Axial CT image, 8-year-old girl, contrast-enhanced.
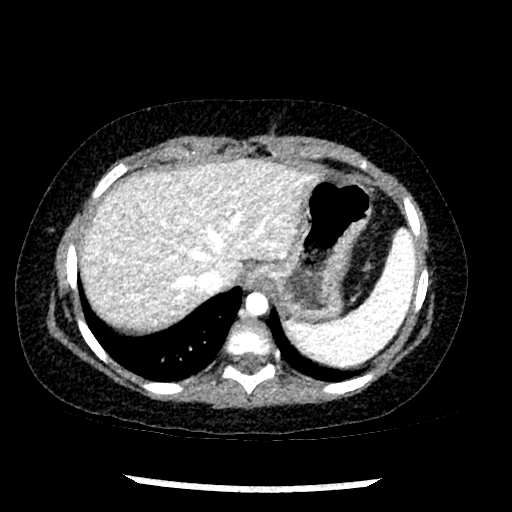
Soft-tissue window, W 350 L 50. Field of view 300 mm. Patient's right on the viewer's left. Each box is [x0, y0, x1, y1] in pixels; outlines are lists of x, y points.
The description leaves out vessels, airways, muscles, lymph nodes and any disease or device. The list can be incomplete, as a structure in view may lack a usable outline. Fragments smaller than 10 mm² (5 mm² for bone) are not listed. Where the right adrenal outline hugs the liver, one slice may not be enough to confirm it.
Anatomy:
Liver: outline 242,157 263,158 323,173 305,195 297,232 287,256 277,260 244,259 241,271 225,287 176,322 159,330 130,334 105,322 86,296 80,274 79,251 82,238 109,191 135,174; 96.4 cm²
Right lung: outline 235,288 240,290 241,300 212,359 195,371 185,367 179,370 174,368 169,379 154,379 124,366 98,340 89,325 88,318 91,318 116,338 145,338 170,329 211,298; 20.0 cm²
Esophagus: [241, 260, 271, 291]; 2.8 cm²
Left lung: outline 273,313 277,318 279,330 283,337 283,340 291,350 291,353 302,360 306,366 309,366 307,370 302,370 295,367 288,362 283,355 276,342 276,339 272,332 272,328 270,326 270,320; 2.0 cm²
Stomach: outline 326,176 343,177 367,186 371,191 371,209 349,252 348,269 340,282 342,305 339,315 328,321 305,322 293,316 276,299 270,262 283,261 290,255 307,195 312,186; 31.3 cm²
Spleen: outline 401,228 405,228 411,237 415,271 409,307 395,334 378,352 355,365 326,365 302,353 288,337 284,322 321,324 341,318 361,306 378,283 394,237; 24.7 cm²
Bones: [66, 246, 77, 287]; outline 80,321 85,324 102,348 105,354 105,360 101,359 85,340 80,330; outline 120,164 122,164 126,168 125,171 118,176 98,196 94,197 94,192 99,183 115,167; [144, 383, 181, 394]; outline 268,364 273,366 273,376 262,380 249,393 237,380 232,379 230,377 224,377 223,375 224,370 230,366 242,374 252,376; [228, 331, 268, 353]; outline 367,375 371,376 370,379 358,388 345,391 342,393 330,393 324,390 330,384 349,381; outline 406,198 409,200 418,216 419,233 417,235 413,232 405,211 404,201; [415, 270, 427, 309]
Skin surface: outline 210,98 288,98 351,108 398,134 418,155 437,185 465,251 465,302 455,335 433,375 415,395 390,413 362,423 287,435 211,435 174,431 78,410 54,396 32,372 18,333 14,285 24,239 48,186 68,158 90,136 113,120 150,106